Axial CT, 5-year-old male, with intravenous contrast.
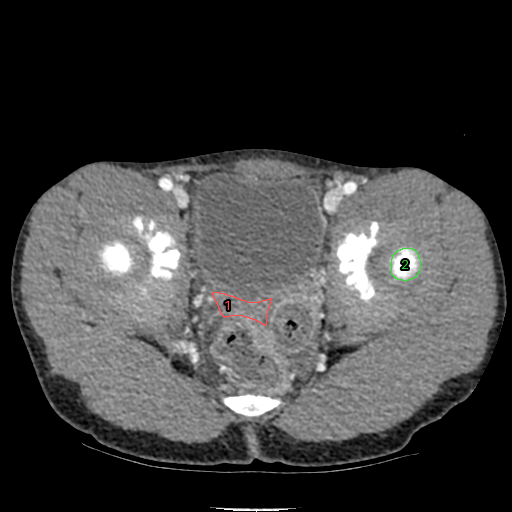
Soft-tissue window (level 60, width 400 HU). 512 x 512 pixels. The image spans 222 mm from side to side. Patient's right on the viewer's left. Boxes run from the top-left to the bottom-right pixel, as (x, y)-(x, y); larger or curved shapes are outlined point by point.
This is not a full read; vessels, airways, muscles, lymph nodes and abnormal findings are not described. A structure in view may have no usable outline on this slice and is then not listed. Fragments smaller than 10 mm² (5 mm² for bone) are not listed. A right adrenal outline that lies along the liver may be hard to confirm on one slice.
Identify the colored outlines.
1: small intestine
2: left femoral head
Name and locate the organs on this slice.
- Small intestine: outline (213, 292) (224, 293) (248, 302) (258, 302) (271, 298) (271, 302) (266, 316) (266, 324) (264, 325) (254, 319) (242, 315) (231, 315) (226, 317) (223, 316) (220, 313) (213, 297)
- Large intestine: outline (320, 267) (315, 355) (309, 377) (303, 381) (287, 365) (274, 341) (269, 329) (269, 316) (277, 297) (303, 284)
- Urinary bladder: outline (216, 173) (257, 182) (306, 180) (317, 187) (323, 215) (323, 244) (317, 265) (306, 279) (286, 291) (250, 300) (215, 287) (202, 278) (196, 262) (196, 199) (202, 181)
- Rectum: outline (232, 317) (254, 322) (269, 336) (287, 370) (289, 386) (286, 390) (278, 395) (269, 395) (222, 388) (212, 348) (219, 328)
- Right femoral head: (101, 241)-(132, 275)
- Left femoral head: (390, 248)-(420, 280)
- Other bones: (134, 219)-(142, 229); (147, 232)-(179, 278); (225, 395)-(277, 415); outline (373, 224) (376, 224) (377, 226) (375, 244) (367, 255) (365, 261) (365, 273) (373, 288) (373, 294) (368, 299) (364, 299) (357, 289) (348, 284) (346, 280) (347, 276) (340, 269) (340, 260) (337, 255) (337, 251) (339, 246) (349, 234) (369, 235)
- Outer skin contour: outline (242, 149) (290, 151) (359, 166) (417, 168) (460, 190) (487, 219) (510, 292) (495, 343) (483, 371) (466, 397) (399, 450) (375, 459) (325, 467) (163, 463) (131, 456) (95, 441) (65, 421) (46, 398) (20, 333) (11, 295) (16, 242) (35, 202) (71, 172) (95, 162) (151, 162)